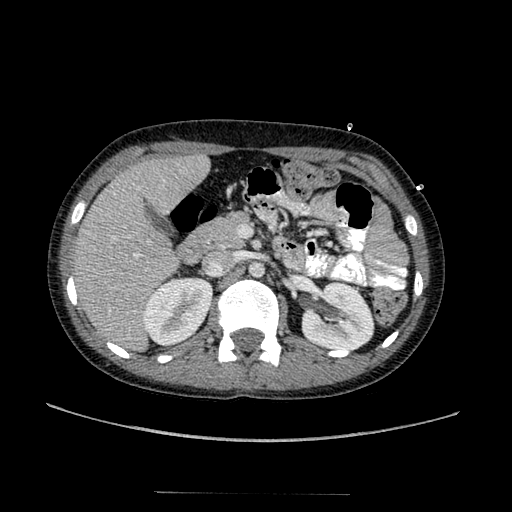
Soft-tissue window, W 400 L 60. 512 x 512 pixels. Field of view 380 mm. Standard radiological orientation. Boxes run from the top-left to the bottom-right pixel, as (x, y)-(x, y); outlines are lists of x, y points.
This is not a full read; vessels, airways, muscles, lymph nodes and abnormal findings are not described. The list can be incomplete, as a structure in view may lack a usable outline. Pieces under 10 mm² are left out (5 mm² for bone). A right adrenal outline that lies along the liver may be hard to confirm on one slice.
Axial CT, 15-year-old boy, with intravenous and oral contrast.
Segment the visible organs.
[{"structure": "liver", "location": ["outline (198, 153) (207, 155) (210, 169) (168, 213) (165, 215) (145, 196) (142, 198) (143, 218) (170, 241) (178, 264) (150, 292) (143, 304) (141, 322) (146, 348) (143, 351) (126, 349) (105, 338) (80, 304) (73, 277) (76, 235) (96, 197) (121, 170) (149, 158)"], "area": "81.4 cm²"},
{"structure": "gallbladder", "location": ["outline (143, 199) (145, 199) (171, 224) (174, 233) (173, 237) (166, 234) (146, 218) (144, 213)"], "area": "2.7 cm²"},
{"structure": "right kidney", "location": ["outline (179, 278) (199, 278) (209, 283) (212, 287) (211, 301) (202, 322) (189, 337) (174, 344) (162, 345) (155, 341) (146, 330) (143, 320) (144, 308) (159, 286)"], "area": "19.4 cm²"},
{"structure": "large intestine", "location": ["outline (193, 190) (218, 204) (221, 209) (218, 214) (201, 221) (183, 235) (176, 230) (174, 227) (174, 223) (169, 216)", "outline (272, 158) (298, 159) (321, 167) (336, 168) (341, 172) (341, 179) (335, 185) (315, 190) (305, 202) (295, 201) (286, 191) (279, 170) (269, 161)", "outline (378, 286) (387, 286) (397, 292) (404, 291) (408, 293) (408, 302) (406, 306) (391, 325) (384, 325) (379, 323) (374, 316) (372, 306) (372, 292)"], "area": "23.5 cm²"},
{"structure": "duodenum", "location": ["outline (210, 220) (214, 220) (215, 223) (211, 234) (203, 246) (201, 258) (194, 264) (185, 263) (177, 255) (177, 246) (195, 228)", "outline (274, 237) (287, 238) (299, 243) (302, 246) (304, 263) (301, 271) (295, 271) (284, 264) (281, 253) (278, 250) (276, 250) (272, 245) (272, 239)"], "area": "9.4 cm²"},
{"structure": "right adrenal gland", "location": ["(198, 271)-(207, 277)"]},
{"structure": "pancreas", "location": ["outline (237, 211) (243, 212) (248, 216) (248, 219) (246, 221) (240, 222) (235, 226) (235, 235) (243, 241) (243, 247) (220, 247) (206, 251) (207, 244) (217, 226) (216, 218) (225, 213)"], "area": "5.7 cm²"},
{"structure": "spinal canal", "location": ["outline (246, 326) (257, 328) (261, 330) (264, 334) (264, 337) (258, 346) (251, 351) (241, 350) (234, 342) (232, 336) (237, 329)"]},
{"structure": "small intestine", "location": ["outline (255, 166) (273, 170) (286, 196) (297, 204) (308, 204) (316, 192) (335, 188) (345, 179) (381, 195) (392, 212) (394, 231) (409, 254) (409, 272) (403, 287) (356, 284) (307, 275) (307, 240) (315, 240) (333, 254) (348, 251) (331, 237) (330, 222) (307, 214) (295, 216) (280, 208) (277, 228) (268, 226) (239, 195) (247, 172)"], "area": "56.0 cm²"},
{"structure": "left kidney", "location": ["outline (332, 282) (341, 282) (354, 288) (364, 299) (373, 318) (372, 336) (357, 349) (348, 350) (317, 345) (307, 339) (302, 332) (302, 316) (308, 310) (315, 312) (322, 321) (330, 324) (334, 324) (339, 319) (340, 310) (329, 302) (323, 294) (324, 287)"], "area": "17.6 cm²"},
{"structure": "bones", "location": ["(67, 278)-(76, 304)", "(71, 202)-(84, 223)", "outline (108, 342) (122, 348) (127, 352) (129, 356) (122, 357) (114, 353) (107, 346)", "(158, 355)-(171, 362)", "outline (242, 280) (259, 282) (269, 288) (275, 296) (278, 309) (275, 338) (280, 346) (277, 365) (260, 358) (265, 351) (260, 347) (265, 336) (262, 331) (254, 327) (241, 327) (231, 332) (229, 337) (234, 344) (231, 352) (236, 358) (222, 362) (218, 359) (220, 342) (224, 334) (219, 323) (218, 301) (232, 284)", "(329, 349)-(348, 357)", "(382, 331)-(397, 347)", "(406, 216)-(416, 234)", "(414, 272)-(422, 295)"]},
{"structure": "skin surface", "location": ["outline (186, 120) (256, 120) (352, 130) (384, 148) (419, 187) (441, 237) (445, 267) (443, 290) (427, 332) (396, 369) (371, 385) (326, 399) (212, 401) (162, 395) (124, 385) (99, 370) (79, 352) (58, 319) (48, 286) (48, 248) (60, 205) (86, 166) (115, 139) (146, 126)"]}]